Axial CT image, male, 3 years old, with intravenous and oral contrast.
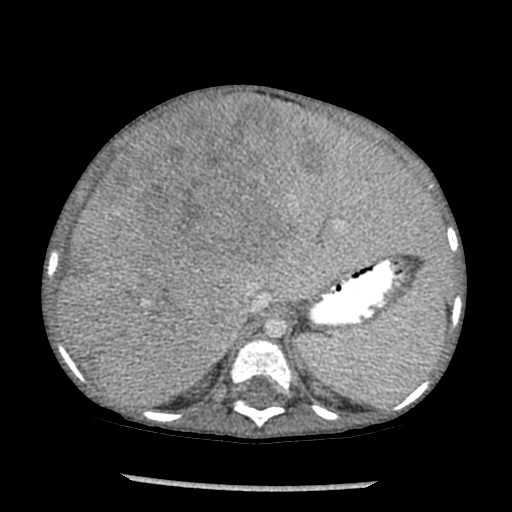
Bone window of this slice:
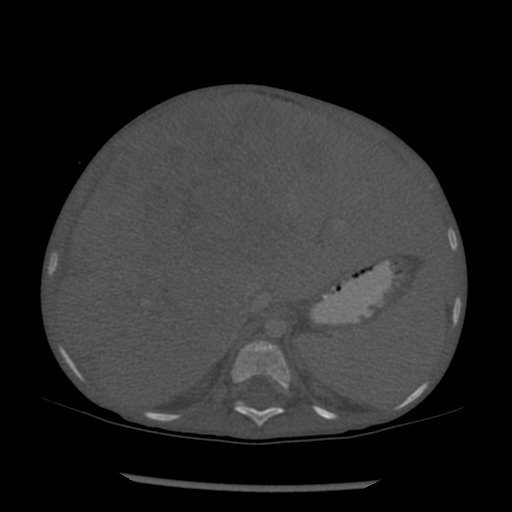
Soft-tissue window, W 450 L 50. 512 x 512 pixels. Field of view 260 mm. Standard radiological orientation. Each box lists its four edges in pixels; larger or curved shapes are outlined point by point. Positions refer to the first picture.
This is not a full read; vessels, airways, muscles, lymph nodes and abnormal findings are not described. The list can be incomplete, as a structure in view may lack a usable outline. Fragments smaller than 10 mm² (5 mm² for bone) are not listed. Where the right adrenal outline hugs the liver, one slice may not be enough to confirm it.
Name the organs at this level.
Liver, right kidney, spinal canal, spleen, stomach and left kidney.
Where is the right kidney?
At left=188, top=377, right=209, bottom=395.
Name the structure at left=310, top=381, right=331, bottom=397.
Left kidney.
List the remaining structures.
- Liver: outline (230, 93) (273, 98) (312, 112) (359, 132) (399, 158) (416, 176) (439, 211) (456, 292) (448, 302) (442, 266) (434, 257) (396, 252) (358, 263) (301, 300) (275, 303) (253, 313) (213, 365) (180, 391) (155, 404) (135, 403) (99, 388) (76, 359) (62, 332) (58, 293) (74, 227) (111, 163) (137, 135) (180, 106)
- Spinal canal: left=241, top=376, right=277, bottom=407
- Spleen: outline (430, 258) (439, 261) (443, 272) (446, 321) (437, 361) (422, 382) (389, 405) (373, 406) (342, 395) (309, 369) (295, 347) (293, 340) (296, 336) (312, 332) (345, 332) (369, 324) (401, 300) (424, 262)
- Stomach: outline (389, 256) (409, 256) (416, 260) (407, 287) (393, 303) (353, 327) (320, 330) (309, 323) (306, 314) (308, 302) (324, 285) (347, 272)
- Bones: left=48, top=252, right=57, bottom=274; outline (60, 346) (64, 349) (69, 358) (73, 362) (76, 369) (80, 373) (83, 379) (82, 380) (74, 373) (64, 359) (59, 350); left=145, top=411, right=178, bottom=421; left=232, top=340, right=290, bottom=388; outline (239, 401) (248, 407) (258, 411) (271, 407) (280, 407) (283, 409) (283, 411) (281, 413) (277, 413) (270, 416) (261, 425) (258, 425) (250, 416) (240, 413) (234, 408) (237, 402); left=313, top=406, right=336, bottom=419; outline (426, 382) (426, 388) (415, 399) (403, 407) (395, 409) (396, 406) (403, 402) (414, 390); left=447, top=228, right=457, bottom=250; left=452, top=298, right=460, bottom=324
- Skin surface: outline (234, 84) (287, 90) (368, 118) (398, 137) (424, 161) (445, 196) (457, 225) (465, 260) (466, 300) (461, 330) (453, 355) (438, 382) (419, 403) (395, 419) (339, 433) (262, 439) (161, 429) (125, 419) (90, 400) (67, 376) (52, 351) (41, 308) (44, 258) (62, 207) (88, 164) (120, 129) (158, 104) (193, 90)